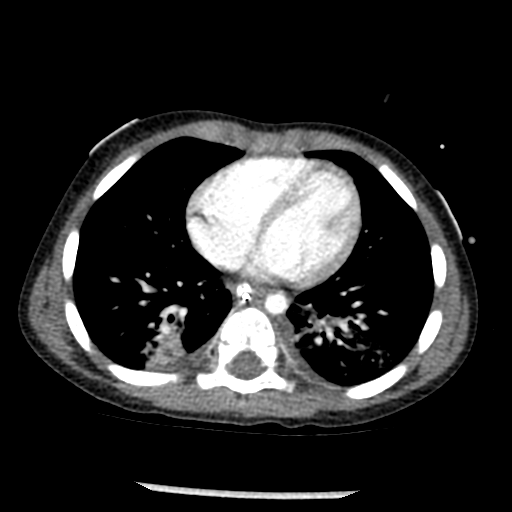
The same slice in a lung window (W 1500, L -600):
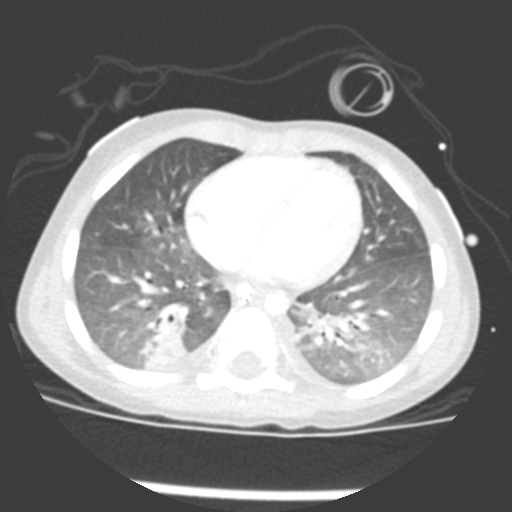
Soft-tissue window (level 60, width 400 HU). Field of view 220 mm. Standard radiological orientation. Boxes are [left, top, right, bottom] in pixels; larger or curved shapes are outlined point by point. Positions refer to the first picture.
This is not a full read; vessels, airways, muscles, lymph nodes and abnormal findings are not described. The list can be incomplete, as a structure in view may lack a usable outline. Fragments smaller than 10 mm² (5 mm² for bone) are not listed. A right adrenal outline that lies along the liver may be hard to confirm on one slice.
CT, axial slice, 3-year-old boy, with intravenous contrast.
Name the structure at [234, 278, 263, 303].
Esophagus.
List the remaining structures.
Right lung: outline 178,138 194,138 241,152 193,188 183,210 186,237 179,240 186,250 192,250 215,271 216,285 213,289 226,290 231,304 212,334 191,350 183,339 188,306 182,303 164,305 146,317 137,328 133,338 143,337 140,346 121,363 94,341 76,301 74,271 80,233 93,206 136,163 159,146 with a hole 145,271 152,274 147,280 149,283 158,287 163,285 169,291 151,295 151,303 141,308 133,298 143,295 132,278 134,275 142,277
Heart: outline 260,155 327,161 345,172 356,189 360,223 351,251 330,276 316,285 291,289 226,271 206,259 190,239 186,209 198,186 223,167
Spinal canal: [232, 351, 260, 378]
Left lung: [290, 313, 303, 325]; outline 328,150 354,154 375,169 411,209 423,229 431,262 431,300 419,333 408,346 391,338 382,340 374,333 368,313 356,310 364,304 363,299 352,301 348,305 350,312 336,315 320,313 312,302 297,300 304,292 332,277 348,260 360,235 368,231 363,226 362,202 353,176 346,167 314,154 with a hole 363,283 362,288 344,297 337,293
Bones: [62, 231, 78, 278]; outline 68,302 73,304 75,307 85,329 89,341 88,350 85,349 79,343 70,329 65,313 65,306; outline 131,156 134,156 135,160 130,166 102,194 95,198 94,192 103,178 116,166; outline 110,365 116,365 135,371 174,374 176,376 176,379 175,381 170,380 166,383 154,386 135,385 128,383 116,376 108,367; outline 247,308 259,310 268,319 274,333 273,345 276,349 273,371 291,386 290,390 265,387 256,392 242,393 223,385 206,389 199,385 198,375 213,373 218,365 218,346 222,340 220,333 223,324 231,313 with a hole 245,348 253,350 262,359 263,364 268,366 261,375 250,380 238,379 224,368 240,350; outline 402,365 405,367 405,371 403,374 390,386 380,392 369,397 358,399 352,398 347,395 347,392 350,389 375,380; outline 383,165 387,166 409,190 415,200 416,206 414,208 397,192 381,172 380,167; outline 434,311 439,311 441,314 441,323 439,329 432,342 426,349 420,352 420,335 428,317; [431, 245, 446, 286]
Skin surface: outline 184,110 220,112 265,122 323,122 354,128 392,146 423,174 443,197 463,232 477,293 478,316 473,342 461,365 446,382 416,403 360,425 337,428 233,426 120,409 81,390 39,357 22,332 19,298 30,262 64,193 93,148 111,132 139,118